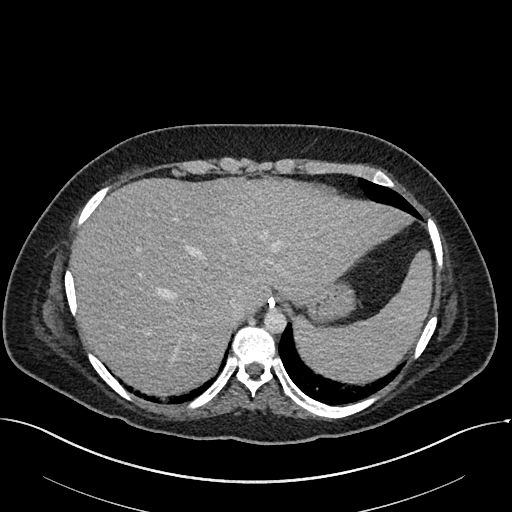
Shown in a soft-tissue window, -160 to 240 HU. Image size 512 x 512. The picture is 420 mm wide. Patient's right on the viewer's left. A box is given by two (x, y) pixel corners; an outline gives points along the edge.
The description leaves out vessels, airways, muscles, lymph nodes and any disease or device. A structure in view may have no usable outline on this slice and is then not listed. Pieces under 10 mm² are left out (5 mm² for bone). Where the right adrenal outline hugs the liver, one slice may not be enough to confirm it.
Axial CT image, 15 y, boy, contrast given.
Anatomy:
[{"structure": "liver", "location": ["outline (146, 179) (185, 183) (276, 179) (339, 198) (388, 206) (411, 215) (414, 220) (370, 248) (306, 303) (297, 304) (280, 289) (272, 287) (263, 301) (247, 312) (241, 301) (230, 297) (226, 302) (232, 312) (231, 328) (212, 375) (177, 393) (155, 395) (126, 381) (91, 345) (77, 318) (78, 295) (70, 265) (74, 241) (100, 204) (116, 190)"]},
{"structure": "spinal canal", "location": ["outline (254, 362) (261, 365) (261, 372) (255, 375) (249, 374) (246, 371) (246, 366)"]},
{"structure": "esophagus", "location": ["outline (270, 295) (277, 295) (283, 300) (285, 304) (283, 311) (268, 310) (265, 307) (266, 300)"]},
{"structure": "left lung", "location": ["outline (287, 328) (291, 330) (293, 347) (302, 363) (315, 376) (338, 384) (339, 389) (344, 392) (345, 394) (340, 403) (319, 401) (305, 393) (292, 380) (278, 351) (282, 334)", "(359, 392)-(367, 396)", "outline (361, 179) (377, 184) (379, 186) (383, 186) (396, 192) (413, 207) (416, 214) (409, 213) (393, 205) (381, 203) (371, 199) (360, 186)"]},
{"structure": "spleen", "location": ["outline (423, 248) (429, 251) (432, 266) (429, 307) (417, 337) (393, 368) (363, 384) (333, 379) (312, 369) (297, 349) (294, 319) (301, 314) (313, 326) (331, 328) (375, 316) (400, 291) (412, 261)"]},
{"structure": "stomach", "location": ["outline (342, 280) (348, 282) (354, 289) (356, 295) (356, 307) (354, 311) (347, 318) (336, 323) (324, 325) (314, 322) (307, 315) (304, 307) (333, 283)"]},
{"structure": "bones", "location": ["outline (67, 272) (71, 274) (74, 284) (76, 308) (73, 313) (70, 309) (68, 297) (66, 294) (65, 276)", "outline (105, 188) (107, 189) (101, 201) (93, 211) (80, 223) (80, 215) (86, 204) (94, 195)", "outline (90, 354) (102, 364) (110, 375) (120, 385) (128, 396) (128, 399) (118, 393) (98, 373) (90, 361)", "outline (248, 327) (262, 329) (271, 337) (273, 342) (271, 359) (280, 361) (290, 380) (309, 398) (327, 406) (340, 408) (373, 400) (362, 409) (342, 417) (318, 415) (302, 407) (285, 392) (273, 365) (269, 369) (272, 376) (252, 395) (250, 389) (237, 377) (239, 370) (237, 364) (214, 396) (205, 403) (192, 407) (191, 404) (218, 379) (229, 359) (240, 360) (234, 351) (233, 343) (238, 332) with a hole (254, 360) (264, 365) (264, 372) (259, 381) (248, 380) (248, 375) (244, 370) (243, 365)", "outline (378, 172) (387, 177) (392, 183) (392, 185) (385, 185) (374, 181) (374, 178)", "outline (432, 318) (435, 318) (436, 320) (435, 327) (424, 348) (420, 354) (416, 356) (415, 354) (417, 344) (425, 327)", "outline (429, 220) (431, 220) (435, 225) (439, 236) (442, 253) (441, 264) (439, 264) (438, 262) (434, 245) (428, 229)"]},
{"structure": "skin surface", "location": ["outline (188, 124) (313, 124) (345, 128) (389, 142) (422, 164) (459, 209) (491, 279) (497, 308) (497, 338) (487, 364) (454, 391) (382, 425) (343, 437) (322, 437) (287, 445) (256, 445) (233, 439) (196, 441) (151, 433) (101, 415) (19, 369) (1, 339) (1, 306) (16, 259) (42, 213) (62, 187) (103, 152) (145, 132)"]}]